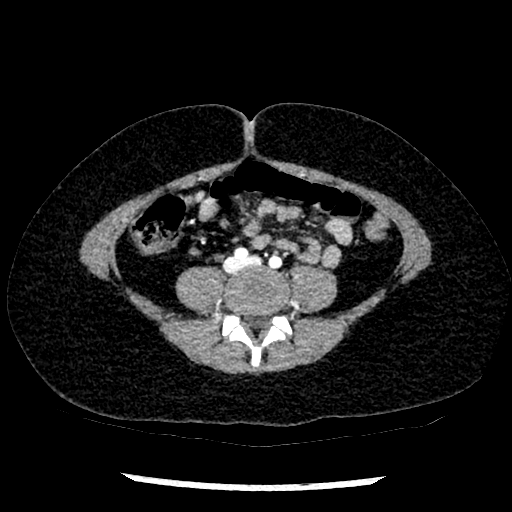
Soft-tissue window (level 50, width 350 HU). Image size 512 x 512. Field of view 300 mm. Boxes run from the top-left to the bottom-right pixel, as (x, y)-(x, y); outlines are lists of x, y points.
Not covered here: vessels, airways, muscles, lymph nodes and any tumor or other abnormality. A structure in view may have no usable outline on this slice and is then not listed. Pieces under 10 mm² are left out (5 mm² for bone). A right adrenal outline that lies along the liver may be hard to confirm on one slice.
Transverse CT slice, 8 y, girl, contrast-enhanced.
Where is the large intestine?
Outline (165, 193) (179, 194) (185, 202) (187, 214) (182, 239) (179, 246) (168, 253) (146, 253) (137, 248) (132, 241) (128, 225) (146, 205); outline (376, 210) (380, 210) (385, 213) (391, 223) (388, 237) (379, 243) (373, 243) (368, 241) (363, 232) (363, 224); 11.9 cm².
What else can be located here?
Small intestine: outline (246, 158) (255, 158) (298, 176) (352, 192) (362, 199) (363, 211) (352, 227) (351, 244) (340, 249) (341, 258) (334, 269) (302, 261) (278, 247) (249, 246) (250, 237) (243, 230) (261, 200) (257, 193) (242, 193) (208, 221) (198, 219) (197, 209) (207, 194) (209, 182) (230, 174); 34.9 cm²
Bones: outline (227, 316) (237, 317) (239, 320) (239, 324) (250, 339) (252, 345) (261, 349) (259, 363) (256, 366) (252, 365) (252, 350) (248, 345) (240, 340) (230, 340) (228, 334) (225, 336) (222, 334) (223, 322); outline (275, 317) (284, 317) (289, 324) (291, 333) (289, 334) (287, 332) (284, 332) (284, 339) (277, 339) (263, 346) (262, 343) (264, 338) (273, 325) (272, 320)
Skin surface: outline (287, 102) (340, 108) (387, 127) (429, 159) (480, 216) (510, 269) (510, 298) (495, 343) (478, 378) (461, 392) (434, 403) (379, 415) (333, 417) (287, 427) (127, 422) (89, 413) (58, 396) (39, 377) (20, 347) (6, 304) (8, 278) (16, 250) (42, 203) (85, 157) (139, 120) (166, 110) (200, 104) (217, 104) (252, 114)